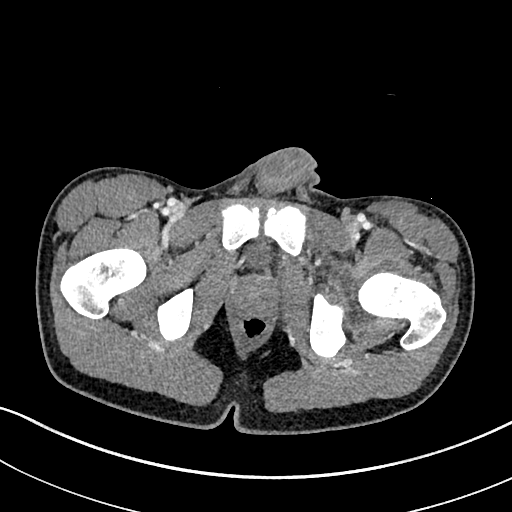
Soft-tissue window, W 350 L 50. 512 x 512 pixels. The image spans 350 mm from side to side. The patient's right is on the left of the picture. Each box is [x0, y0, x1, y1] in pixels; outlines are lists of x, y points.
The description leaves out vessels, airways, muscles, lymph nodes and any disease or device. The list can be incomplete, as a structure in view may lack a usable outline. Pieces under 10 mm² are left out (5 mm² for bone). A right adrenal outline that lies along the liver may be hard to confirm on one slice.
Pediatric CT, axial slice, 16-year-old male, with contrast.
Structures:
| Organ or tissue | Where |
|---|---|
| Right proximal femur | outline 118,248 132,249 142,257 146,267 145,277 137,286 110,298 108,311 103,317 99,319 86,317 76,311 65,299 60,290 60,281 69,267 86,257; 18.9 cm² |
| Prostate | outline 249,273 268,274 276,281 278,286 278,296 275,304 271,308 260,312 247,312 237,308 230,301 229,293 233,281 237,277; 7.7 cm² |
| Rectum | outline 238,314 264,316 269,322 269,328 266,335 254,345 241,345 236,339 233,325 234,317; 4.5 cm² |
| Urinary bladder | outline 255,240 270,242 274,246 273,260 271,268 268,271 247,269 241,263 242,249 244,245 247,242; 4.3 cm² |
| Left proximal femur | outline 379,272 388,272 423,283 439,296 446,319 440,331 425,345 416,349 404,349 400,339 410,327 407,318 380,317 368,313 361,307 358,301 359,288 369,277; 19.3 cm² |
| Other bones | outline 187,289 190,289 193,293 189,325 186,331 180,337 175,339 166,339 160,332 158,322 158,309 161,305 171,298; outline 237,204 242,205 249,210 256,208 258,211 259,226 257,234 254,237 247,239 233,249 227,249 222,242 224,229 224,217 222,213 225,209; outline 288,206 296,208 305,218 303,240 301,248 296,255 286,251 275,239 266,234 264,231 264,223 268,217 268,211 271,208 279,211; outline 319,294 330,305 337,306 342,311 341,329 345,340 336,353 330,357 319,355 313,350 310,344 310,325 312,320 314,298 |
| Skin surface | outline 284,148 299,148 308,153 315,162 320,185 334,196 399,196 420,200 445,212 461,230 473,262 473,314 463,348 437,389 416,407 378,423 296,437 258,437 243,433 228,421 210,429 195,430 165,425 99,403 60,383 50,371 42,349 35,282 42,227 62,189 78,176 103,167 142,170 183,186 205,188 |